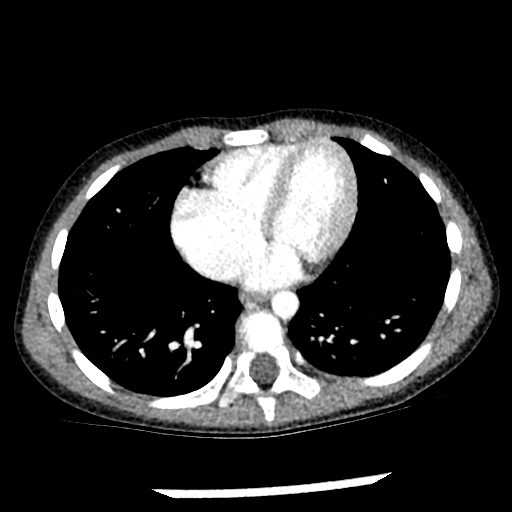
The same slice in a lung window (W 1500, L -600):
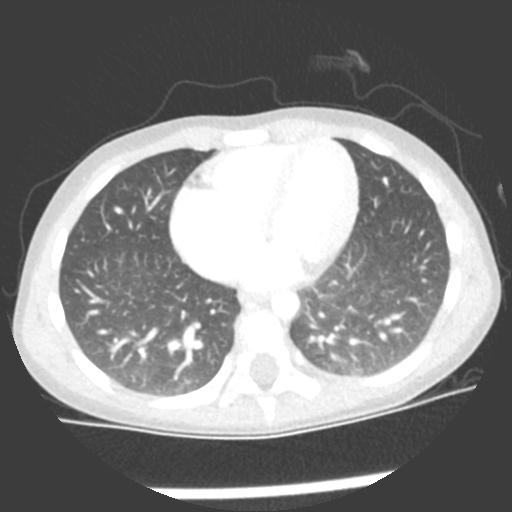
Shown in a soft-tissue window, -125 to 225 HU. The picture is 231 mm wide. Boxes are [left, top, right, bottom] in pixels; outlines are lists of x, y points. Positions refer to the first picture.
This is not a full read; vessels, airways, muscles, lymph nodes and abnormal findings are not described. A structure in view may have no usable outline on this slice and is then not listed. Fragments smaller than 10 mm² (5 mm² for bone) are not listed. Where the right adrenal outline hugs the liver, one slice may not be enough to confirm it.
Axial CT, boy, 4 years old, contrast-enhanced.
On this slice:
Right lung: outline 179,148 203,152 213,150 214,153 188,175 175,194 169,212 169,237 173,249 196,274 233,288 240,309 233,322 233,344 217,372 206,383 185,392 178,388 174,393 137,391 102,370 78,344 66,321 60,298 60,266 68,236 86,205 119,172 149,156 with a hole 193,321 200,323 196,338 204,346 192,351 193,361 174,380 175,368 185,358 185,351 178,350 170,355 166,344 171,339 179,339 with a hole 153,327 158,332 146,344 147,356 141,362 135,343 with a hole 115,337 128,337 130,340 112,359 109,346. The heart is at outline 316,137 325,138 344,150 351,161 356,186 356,208 351,227 322,271 308,283 297,287 248,289 217,281 195,270 180,254 171,234 174,205 194,173 216,156 236,148 298,142. The esophagus is at [240, 291, 270, 309]. Spinal canal: outline 258,353 266,353 270,355 275,358 279,364 279,372 275,379 269,384 257,383 253,380 250,375 250,362 254,360 256,354. Left lung: outline 343,139 391,158 418,180 435,205 449,253 449,272 443,298 422,339 404,357 374,372 356,366 342,373 318,367 306,358 290,337 290,325 302,309 299,293 309,289 318,292 316,283 346,244 356,221 358,176 350,154 341,143 with a hole 401,312 402,316 388,327 376,323 392,313 with a hole 340,323 344,327 336,333 338,337 332,346 325,343 321,349 315,342 310,344 307,341 311,335 326,335. Skeleton: [47, 293, 63, 330]; [51, 229, 67, 268]; outline 75,350 82,354 107,377 108,386 111,391 107,391 96,385 80,369 73,355 73,352; outline 115,166 118,167 117,169 106,183 93,195 90,197 86,197 87,191 93,182 107,170; outline 227,357 231,361 230,370 222,383 217,395 211,401 196,406 184,408 159,408 152,405 153,402 162,398 169,398 188,394 202,388 216,376 223,366; [220, 399, 227, 405]; outline 246,130 262,130 266,133 266,137 257,144 232,145 226,142 225,137 231,132; outline 260,312 270,314 277,320 281,332 281,344 288,352 291,365 309,379 314,380 319,386 318,392 312,397 308,398 291,389 280,392 273,391 273,385 280,374 280,366 277,359 265,350 255,351 248,363 249,376 258,390 247,393 235,391 230,386 231,379 237,369 238,358 244,352 253,351 246,339 246,332 242,330 244,329 244,320; [258, 397, 274, 420]; [295, 354, 303, 363]; [361, 134, 390, 154]; outline 427,344 429,344 430,347 425,357 415,368 401,379 380,386 365,383 365,380 373,378 388,371 401,363 422,346; [420, 173, 440, 201]; [445, 269, 460, 310]; [446, 222, 462, 252]. Outer skin contour at outline 296,108 350,112 394,126 431,150 463,187 483,226 498,280 494,315 466,358 424,391 383,411 292,433 251,437 176,433 103,419 69,405 44,387 26,365 18,347 14,327 16,305 36,230 51,201 72,172 105,145 159,124 194,117 246,116.